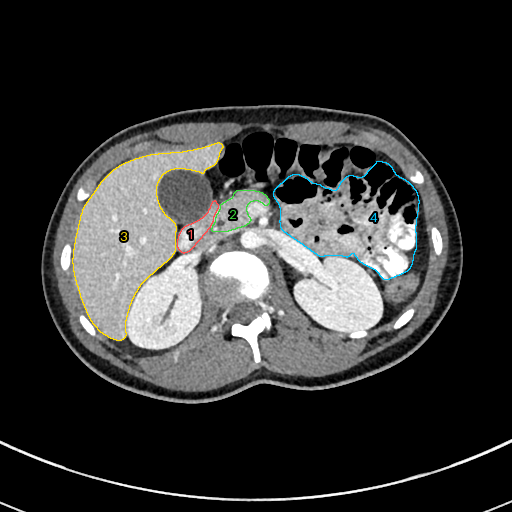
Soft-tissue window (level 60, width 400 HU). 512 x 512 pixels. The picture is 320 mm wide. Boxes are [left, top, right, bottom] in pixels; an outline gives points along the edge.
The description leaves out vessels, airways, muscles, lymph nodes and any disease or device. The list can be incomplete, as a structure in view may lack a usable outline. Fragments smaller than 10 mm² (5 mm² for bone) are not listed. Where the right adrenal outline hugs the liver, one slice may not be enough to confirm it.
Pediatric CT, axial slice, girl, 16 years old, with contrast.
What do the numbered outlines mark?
1: duodenum
2: pancreas
3: liver
4: small bowel
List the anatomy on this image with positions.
Vertebral canal at outline 240,301 250,301 255,303 259,309 258,315 246,323 239,323 233,321 230,317 231,308 233,304. Liver: outline 217,142 223,146 218,159 203,173 175,168 159,179 156,195 164,213 175,223 175,251 135,293 125,321 125,337 121,340 108,337 90,320 73,271 74,243 84,205 100,182 125,162 150,154 192,150. Gallbladder: outline 173,170 187,170 201,174 208,181 211,188 211,201 206,210 198,218 183,224 175,221 167,214 158,196 160,180 164,175. Pancreas at outline 236,190 255,190 262,192 269,199 269,203 267,205 264,205 257,200 251,201 246,207 247,213 251,219 249,223 228,231 212,231 211,228 215,221 216,214 220,208 220,204 231,198. Duodenum: outline 214,200 218,204 218,208 213,217 213,221 210,227 189,251 184,253 181,252 177,247 177,239 181,229 184,226 201,218 208,211 212,201. Small bowel at outline 376,161 388,163 397,175 408,181 419,200 412,264 407,271 389,279 383,279 353,253 347,257 319,256 284,232 279,222 280,208 273,196 274,189 292,174 335,190 346,176 361,177. The large bowel is at outline 257,131 316,144 322,149 361,145 371,149 376,159 362,175 349,173 334,189 300,173 291,173 274,184 258,182 247,176 232,178 222,174 217,167 226,144 238,142; outline 411,271 417,271 419,273 419,280 412,295 405,302 400,304 392,304 388,302 384,296 385,285 392,279. Right kidney at outline 178,264 192,266 197,273 197,288 201,299 199,321 181,341 170,347 149,349 134,344 128,336 126,326 136,295 151,277 168,266. Left kidney: outline 328,256 347,258 355,262 367,272 377,287 382,301 382,313 378,321 368,329 330,329 312,318 296,300 294,285 302,278 311,278 335,292 340,288 339,282 323,265 324,259. Bone: [60, 245, 70, 269]; [78, 188, 88, 200]; [80, 315, 95, 335]; outline 232,251 241,251 252,254 265,266 267,270 268,284 266,289 258,297 252,299 243,295 239,291 241,282 238,279 234,277 220,277 211,269 213,262 221,255 225,252; outline 264,312 269,317 270,325 268,328 265,327 257,335 257,347 259,350 260,360 256,362 254,360 250,344 245,338 233,335 231,332 231,328 235,323 247,326; [350, 331, 366, 338]; [394, 309, 413, 328]; [410, 172, 423, 183]; [432, 228, 442, 254]. The body surface (skin) is at outline 262,104 296,104 369,114 390,123 415,146 445,187 459,225 463,259 451,305 432,333 407,357 383,371 336,387 294,389 262,384 214,401 178,403 141,395 111,383 93,371 70,348 46,304 41,276 42,249 50,218 62,191 76,169 96,148 134,124 184,110.